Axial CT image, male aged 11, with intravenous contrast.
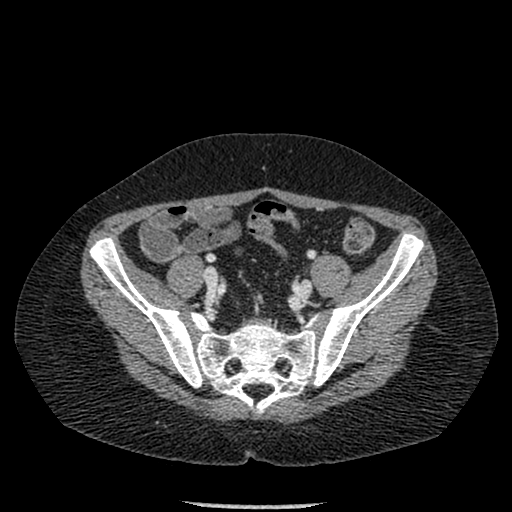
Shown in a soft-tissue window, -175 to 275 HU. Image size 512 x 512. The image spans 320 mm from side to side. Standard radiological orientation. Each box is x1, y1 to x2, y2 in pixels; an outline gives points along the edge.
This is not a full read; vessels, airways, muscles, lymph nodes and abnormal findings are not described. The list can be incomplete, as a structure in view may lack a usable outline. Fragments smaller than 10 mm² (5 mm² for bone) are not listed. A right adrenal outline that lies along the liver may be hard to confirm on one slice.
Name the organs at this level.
Small intestine and large intestine.
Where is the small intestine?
Outline [190, 205, 230, 208, 233, 211, 232, 218, 240, 226, 239, 234, 234, 240, 210, 249, 180, 253, 162, 263, 151, 260, 143, 252, 138, 241, 140, 224, 153, 213, 165, 208].
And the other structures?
Large intestine: outline [265, 198, 273, 198, 284, 203, 292, 211, 299, 223, 299, 228, 297, 229, 282, 221, 275, 220, 273, 222, 277, 235, 283, 246, 286, 259, 282, 258, 272, 247, 253, 237, 246, 229, 245, 221, 248, 212, 255, 203]; x1=342 y1=218 x2=375 y2=253
Skeleton: outline [105, 238, 109, 238, 113, 242, 123, 270, 141, 296, 153, 306, 178, 312, 178, 319, 187, 331, 201, 374, 201, 383, 198, 386, 192, 385, 175, 366, 152, 321, 120, 290, 92, 257, 90, 249]; x1=192 y1=313 x2=209 y2=331; outline [250, 319, 261, 320, 284, 336, 295, 336, 306, 330, 313, 332, 315, 337, 315, 358, 304, 391, 291, 397, 278, 398, 262, 411, 258, 410, 257, 405, 274, 392, 272, 384, 245, 383, 241, 390, 252, 400, 249, 405, 237, 396, 227, 395, 215, 388, 214, 379, 202, 371, 197, 351, 203, 334, 229, 336, 238, 332, 244, 326, 244, 321] with a hole [236, 357, 242, 361, 245, 370, 228, 378, 223, 374, 223, 364] with a hole [279, 357, 293, 366, 287, 378, 270, 370]; outline [405, 234, 410, 234, 423, 243, 415, 260, 396, 286, 363, 315, 355, 327, 339, 363, 320, 385, 316, 385, 314, 380, 318, 364, 318, 350, 333, 311, 339, 307, 356, 304, 374, 290, 390, 268]
Outer skin contour: outline [228, 133, 302, 134, 347, 146, 421, 193, 460, 230, 489, 284, 497, 317, 497, 336, 477, 383, 459, 410, 435, 436, 408, 447, 340, 463, 307, 467, 280, 467, 258, 461, 237, 465, 198, 465, 133, 453, 87, 437, 67, 426, 47, 403, 22, 359, 14, 333, 20, 292, 40, 253, 81, 206, 142, 166, 187, 142]